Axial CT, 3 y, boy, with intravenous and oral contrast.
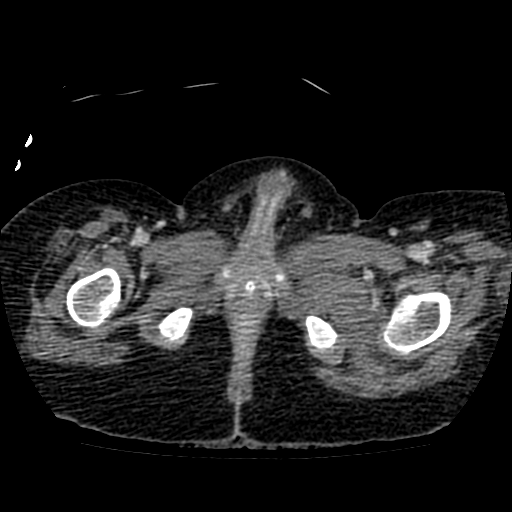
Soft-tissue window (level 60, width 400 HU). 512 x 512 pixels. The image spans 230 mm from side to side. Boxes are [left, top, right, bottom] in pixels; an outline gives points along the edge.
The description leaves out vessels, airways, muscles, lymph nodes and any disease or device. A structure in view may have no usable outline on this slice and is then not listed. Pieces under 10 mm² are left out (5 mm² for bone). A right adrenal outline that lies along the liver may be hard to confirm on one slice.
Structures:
Upper right femur at [66, 267, 120, 326]. Upper left femur at outline 428,292 442,292 449,298 451,310 449,326 438,338 427,345 405,352 393,350 384,340 384,331 396,304 403,297. The remaining bones are at [159, 308, 191, 340]; [306, 316, 336, 348]. Body surface (skin) at outline 263,156 290,158 314,168 365,211 374,210 401,196 448,189 486,190 505,202 510,209 510,303 485,367 460,408 442,427 420,437 303,451 180,448 105,435 60,416 46,401 29,373 1,302 1,225 33,200 76,182 123,179 177,196 223,166.